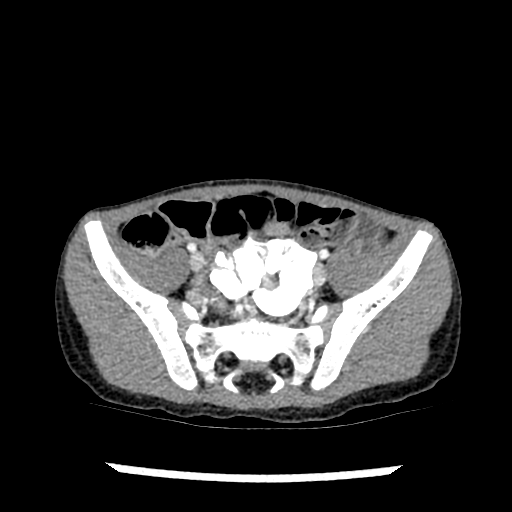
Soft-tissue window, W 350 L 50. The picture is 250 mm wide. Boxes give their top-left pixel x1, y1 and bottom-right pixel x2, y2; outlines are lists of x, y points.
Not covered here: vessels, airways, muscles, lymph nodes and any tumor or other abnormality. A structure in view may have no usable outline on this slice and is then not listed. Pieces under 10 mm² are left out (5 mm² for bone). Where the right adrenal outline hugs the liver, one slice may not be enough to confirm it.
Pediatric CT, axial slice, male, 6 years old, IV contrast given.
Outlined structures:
- Small intestine: outline [239, 194, 277, 196, 359, 210, 383, 225, 385, 245, 369, 256, 360, 256, 345, 247, 320, 247, 312, 269, 313, 285, 290, 313, 271, 316, 258, 307, 250, 293, 230, 299, 209, 279, 214, 258, 210, 222, 215, 203, 220, 198]
- Large intestine: outline [170, 198, 212, 201, 213, 207, 208, 221, 212, 248, 209, 259, 206, 258, 201, 246, 196, 241, 184, 237, 173, 223, 171, 225, 177, 233, 176, 242, 152, 257, 135, 251, 121, 240, 120, 229, 129, 217, 144, 210, 158, 212, 157, 204]; outline [202, 271, 206, 272, 208, 284, 216, 290, 228, 304, 229, 309, 225, 313, 218, 313, 214, 309, 215, 299, 212, 296, 204, 295, 194, 286, 194, 277, 199, 272]
- Skeleton: outline [98, 220, 111, 250, 127, 274, 143, 288, 168, 301, 167, 308, 177, 322, 177, 332, 196, 380, 191, 389, 186, 389, 173, 380, 147, 326, 114, 291, 97, 268, 84, 226, 89, 221]; x1=182 y1=303 x2=198 y2=319; outline [251, 319, 294, 329, 316, 325, 321, 328, 323, 341, 313, 349, 311, 367, 300, 383, 292, 383, 296, 372, 294, 361, 282, 351, 267, 361, 240, 359, 231, 350, 221, 351, 209, 370, 214, 377, 211, 381, 206, 378, 208, 373, 197, 367, 194, 348, 185, 339, 191, 324, 216, 328, 248, 322]; x1=223 y1=373 x2=237 y2=392; x1=271 y1=374 x2=283 y2=392; outline [419, 230, 428, 233, 432, 238, 409, 283, 360, 332, 336, 377, 324, 387, 313, 388, 312, 381, 330, 339, 333, 323, 343, 310, 342, 304, 377, 283, 394, 266]; x1=312 y1=306 x2=327 y2=323
- Outer skin contour: outline [212, 180, 274, 180, 302, 184, 416, 216, 434, 225, 450, 250, 461, 290, 459, 343, 448, 373, 431, 388, 410, 398, 359, 409, 326, 421, 299, 424, 181, 417, 117, 405, 91, 391, 68, 365, 56, 324, 56, 276, 70, 232, 80, 218, 96, 208]